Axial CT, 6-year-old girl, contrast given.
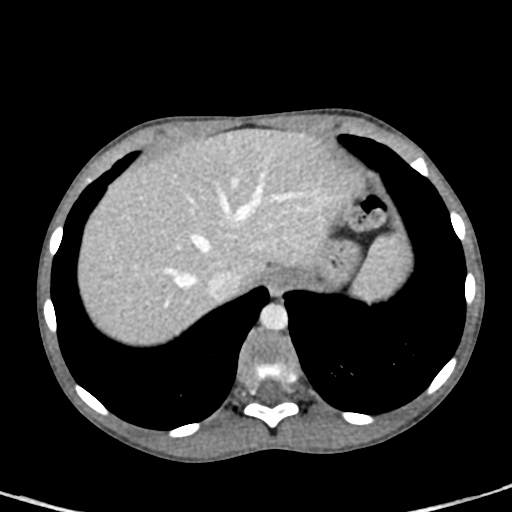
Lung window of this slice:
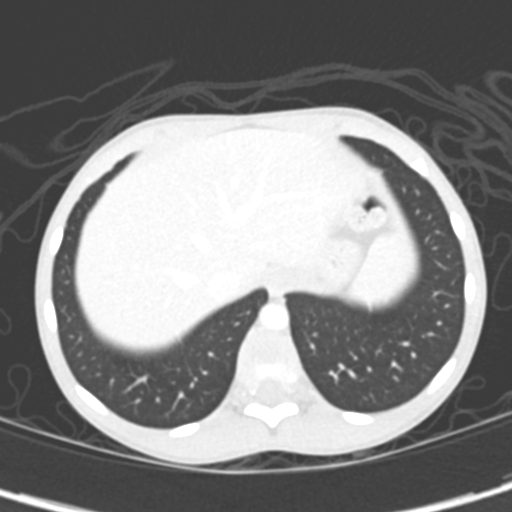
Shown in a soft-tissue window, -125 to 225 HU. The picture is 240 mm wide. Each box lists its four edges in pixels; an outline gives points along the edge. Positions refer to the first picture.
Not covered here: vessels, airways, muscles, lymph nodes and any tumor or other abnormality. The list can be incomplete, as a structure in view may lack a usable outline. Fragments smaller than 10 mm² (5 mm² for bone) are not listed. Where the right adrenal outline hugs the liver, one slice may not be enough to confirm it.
On this slice:
[{"structure": "right lung", "location": ["outline (132, 153) (134, 157) (105, 186) (81, 230) (75, 260) (75, 285) (92, 328) (118, 346) (151, 350) (179, 340) (212, 312) (257, 288) (264, 288) (268, 296) (241, 342) (235, 375) (224, 399) (206, 417) (170, 429) (143, 427) (119, 417) (74, 378) (60, 348) (52, 301) (52, 264) (72, 207) (93, 182)"]},
{"structure": "liver", "location": ["outline (245, 128) (316, 136) (332, 148) (338, 159) (363, 177) (364, 184) (346, 202) (329, 236) (317, 250) (311, 267) (301, 269) (281, 261) (270, 261) (255, 285) (215, 305) (160, 344) (132, 344) (106, 334) (88, 314) (77, 277) (83, 235) (96, 206) (110, 186) (136, 164) (221, 132)"]},
{"structure": "vertebral canal", "location": ["outline (270, 379) (279, 382) (284, 389) (283, 399) (278, 404) (272, 406) (260, 403) (257, 400) (255, 393) (259, 383) (264, 380)"]},
{"structure": "esophagus", "location": ["outline (275, 263) (287, 266) (291, 271) (292, 275) (291, 285) (280, 295) (277, 296) (272, 295) (269, 292) (264, 282) (264, 273) (266, 268) (270, 264)"]},
{"structure": "left lung", "location": ["outline (346, 136) (366, 138) (388, 148) (435, 189) (461, 245) (465, 265) (465, 316) (455, 350) (425, 388) (412, 399) (376, 413) (339, 409) (318, 392) (302, 368) (290, 334) (290, 316) (286, 308) (286, 294) (310, 292) (336, 296) (372, 309) (398, 297) (416, 274) (418, 257) (414, 241) (382, 172) (340, 140)"]},
{"structure": "stomach", "location": ["outline (336, 237) (351, 239) (360, 244) (363, 249) (362, 261) (347, 284) (335, 292) (313, 291) (294, 286) (294, 270) (312, 273) (315, 270) (314, 264) (321, 248) (329, 240)"]},
{"structure": "large bowel", "location": ["outline (365, 187) (377, 188) (386, 197) (390, 205) (390, 217) (386, 224) (375, 229) (355, 232) (348, 228) (342, 220) (342, 212) (352, 196) (357, 191)"]},
{"structure": "spleen", "location": ["outline (386, 233) (399, 236) (405, 241) (409, 254) (407, 271) (400, 283) (384, 297) (373, 301) (360, 299) (351, 294) (349, 289) (364, 265) (373, 244) (381, 235)"]},
{"structure": "bone", "location": ["left=44, top=300, right=55, bottom=330", "left=49, top=227, right=61, bottom=253", "left=76, top=386, right=106, bottom=414", "left=170, top=424, right=198, bottom=436", "outline (287, 402) (295, 404) (298, 409) (297, 412) (283, 417) (273, 426) (269, 425) (261, 418) (249, 415) (244, 411) (245, 408) (252, 403) (256, 403) (271, 409)", "left=258, top=366, right=279, bottom=377", "left=344, top=413, right=371, bottom=424", "left=411, top=158, right=427, bottom=175", "left=428, top=359, right=455, bottom=392", "left=451, top=213, right=464, bottom=238", "left=465, top=274, right=475, bottom=302"]},
{"structure": "body surface (skin)", "location": ["outline (317, 108) (363, 112) (403, 134) (428, 157) (465, 213) (482, 271) (483, 304) (477, 332) (458, 379) (441, 401) (409, 428) (380, 443) (342, 453) (267, 450) (224, 461) (189, 463) (151, 455) (107, 433) (88, 419) (64, 390) (46, 349) (39, 318) (44, 245) (77, 177) (90, 159) (109, 142) (149, 120)"]}]